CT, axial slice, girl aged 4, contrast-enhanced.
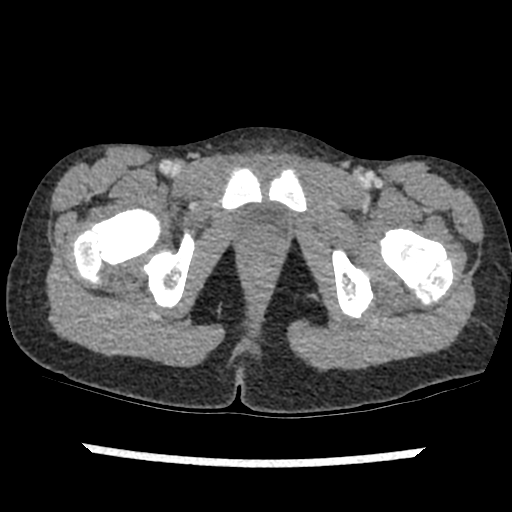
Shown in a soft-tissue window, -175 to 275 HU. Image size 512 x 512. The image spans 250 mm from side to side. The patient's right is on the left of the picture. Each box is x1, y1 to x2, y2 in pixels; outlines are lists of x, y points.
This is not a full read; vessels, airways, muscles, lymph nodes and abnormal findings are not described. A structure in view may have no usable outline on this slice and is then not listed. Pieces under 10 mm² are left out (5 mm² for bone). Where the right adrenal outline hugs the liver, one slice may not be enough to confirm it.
On this slice:
| Label | Position |
|---|---|
| Urinary bladder | x1=239 y1=202 x2=292 y2=235 |
| Rectum | x1=244 y1=253 x2=273 y2=297 |
| Right proximal femur | outline [135, 208, 146, 209, 155, 217, 159, 231, 154, 244, 147, 251, 119, 263, 111, 264, 103, 259, 97, 272, 100, 280, 96, 283, 87, 280, 75, 262, 75, 241, 93, 226, 120, 212] |
| Left proximal femur | outline [400, 228, 437, 242, 447, 252, 453, 276, 447, 289, 433, 303, 422, 302, 382, 257, 380, 243, 384, 233] |
| Other bones | outline [186, 233, 193, 240, 194, 250, 188, 267, 184, 290, 175, 305, 171, 307, 161, 306, 154, 299, 148, 285, 148, 275, 143, 267, 154, 255, 162, 251, 175, 254]; x1=221 y1=168 x2=262 y2=209; x1=268 y1=169 x2=306 y2=211; x1=332 y1=250 x2=373 y2=317 |
| Skin surface | outline [250, 127, 294, 130, 365, 158, 410, 155, 440, 158, 463, 167, 485, 186, 510, 231, 511, 271, 510, 301, 491, 353, 480, 370, 468, 377, 383, 403, 329, 412, 277, 414, 240, 405, 187, 409, 131, 399, 49, 371, 21, 349, 6, 312, 3, 287, 28, 204, 55, 164, 76, 150, 96, 144, 175, 145] |